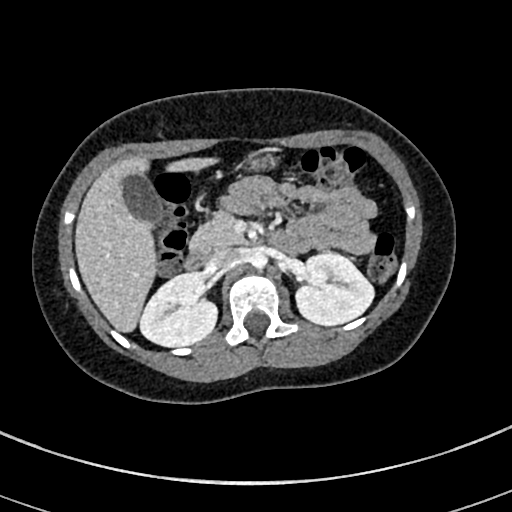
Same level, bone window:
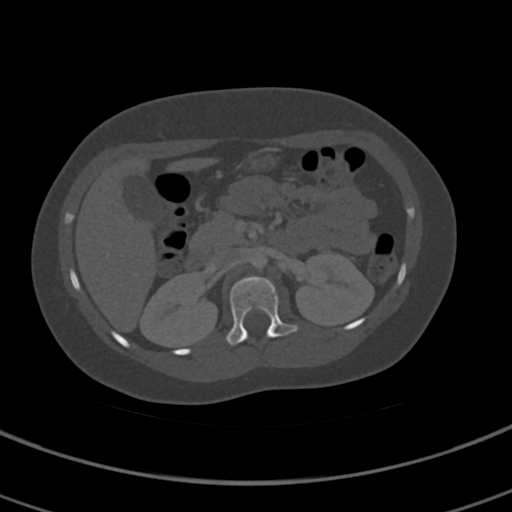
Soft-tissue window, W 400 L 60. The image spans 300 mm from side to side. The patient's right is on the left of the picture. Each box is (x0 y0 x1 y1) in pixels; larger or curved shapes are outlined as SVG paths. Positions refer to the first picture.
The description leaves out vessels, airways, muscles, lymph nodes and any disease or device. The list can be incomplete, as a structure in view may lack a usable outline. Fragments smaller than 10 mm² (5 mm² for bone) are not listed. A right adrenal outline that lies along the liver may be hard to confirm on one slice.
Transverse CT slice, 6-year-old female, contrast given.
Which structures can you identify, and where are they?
Liver: outline M128 158L149 160L147 169L125 171L119 178L117 189L127 215L151 234L155 269L137 322L126 333L108 321L82 279L76 257L75 229L86 194L96 178L112 164Z; (167 157 219 171). Gallbladder: (120 172 162 225). The right kidney is at outline M185 272L199 274V284L194 291L193 301L197 303L207 300L216 306L215 325L205 337L192 345L184 347L158 345L142 334L139 326L140 318L153 294L167 281Z. The large intestine is at outline M161 172L183 173L191 183V193L185 203L189 211L187 217L189 237L182 253V268L181 271L169 277H160L157 273V252L154 238V228L165 217L163 203L152 183L154 175Z; (299 144 368 190); (366 230 398 285). The duodenum is at outline M206 244L213 246L216 249V252L197 269L189 271L185 269L184 261L188 253L197 246Z. Pancreas at outline M219 210L225 211L234 219L231 225L233 230L238 233L244 234L247 239V243L223 245L200 243L189 249V242L198 227L211 219Z. Small intestine: outline M251 175L265 176L279 183L309 185L326 192L356 187L377 207V214L368 220L369 229L375 234L371 250L362 255L336 248L311 249L299 255L279 251L270 243V232L284 228L293 215L304 216L309 204L294 199L286 206L254 214H237L223 209L220 201L229 186Z. The stomach is at (240 152 279 173). Spinal canal at (243 309 269 333). The left kidney is at outline M322 253L339 254L347 258L374 289L373 299L368 307L359 316L345 323L331 326L314 323L299 312L296 304L297 289L312 281L305 261L311 256Z. The bones are at (65 212 73 223); (69 269 80 290); (111 331 129 347); (173 348 190 355); outline M245 277H262L268 279L273 284L278 299L277 314L284 324L296 325L297 329L295 331L276 337H267L266 331L271 322L270 317L257 307V304L253 301L251 309L243 317L242 322L247 331V338L233 345L226 340L225 338L234 324L230 291L236 282Z; (344 318 364 329); (397 263 406 285); (406 207 414 217). Skin surface: outline M233 88H300L335 94L366 107L407 137L433 166L451 200L455 219L451 276L435 312L415 343L393 364L371 375L321 387L269 389L211 403H163L140 399L103 384L83 371L50 330L38 303L32 275L36 222L52 184L70 156L103 122L150 100Z.